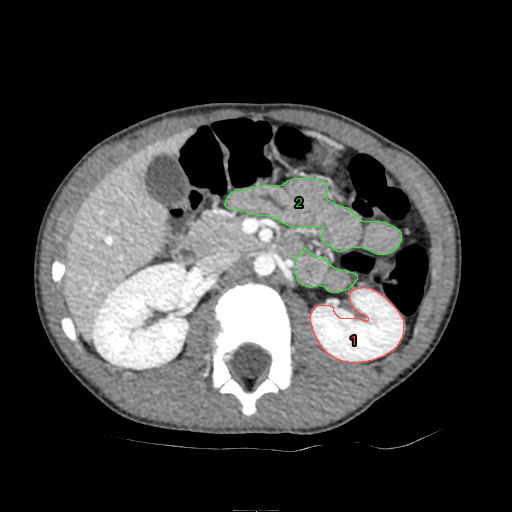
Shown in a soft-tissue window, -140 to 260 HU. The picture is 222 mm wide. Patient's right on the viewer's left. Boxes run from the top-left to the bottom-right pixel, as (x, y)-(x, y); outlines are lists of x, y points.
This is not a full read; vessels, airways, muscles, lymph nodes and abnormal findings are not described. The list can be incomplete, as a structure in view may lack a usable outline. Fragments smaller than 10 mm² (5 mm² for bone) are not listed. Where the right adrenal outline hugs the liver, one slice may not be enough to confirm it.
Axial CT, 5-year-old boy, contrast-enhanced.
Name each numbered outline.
1: left kidney
2: small bowel
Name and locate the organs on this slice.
| Organ or tissue | Where |
|---|---|
| Vertebral canal | (231, 345)-(267, 377) |
| Liver | outline (190, 128) (195, 130) (183, 140) (177, 154) (156, 153) (143, 173) (148, 196) (166, 212) (163, 246) (107, 293) (93, 320) (89, 342) (78, 329) (66, 300) (66, 245) (76, 215) (90, 192) (116, 166) (146, 146); area 21.0 cm² |
| Gallbladder | (145, 154)-(188, 206); area 3.4 cm² |
| Stomach | (307, 142)-(340, 174); area 1.4 cm² |
| Pancreas | (189, 215)-(265, 254); area 3.6 cm² |
| Duodenum | (174, 240)-(205, 263); (280, 237)-(301, 256); area 1.8 cm² |
| Small bowel | outline (293, 178) (326, 182) (325, 196) (328, 200) (349, 208) (360, 220) (380, 221) (394, 226) (401, 232) (399, 245) (386, 254) (377, 254) (362, 247) (336, 251) (322, 241) (322, 227) (291, 227) (272, 216) (248, 213) (224, 205) (233, 191) (261, 185) (278, 186); outline (304, 248) (315, 256) (325, 258) (335, 268) (355, 273) (357, 275) (357, 279) (348, 289) (338, 292) (330, 292) (320, 285) (312, 287) (302, 285) (298, 282) (294, 273) (294, 258) (300, 255); area 15.0 cm² |
| Large bowel | outline (241, 116) (264, 120) (275, 127) (290, 126) (300, 130) (311, 138) (306, 162) (299, 166) (290, 164) (271, 139) (265, 147) (273, 161) (271, 178) (263, 183) (230, 189) (221, 197) (208, 197) (187, 237) (173, 246) (171, 257) (160, 257) (167, 240) (168, 210) (182, 206) (190, 192) (188, 178) (178, 159) (183, 143) (200, 124); outline (347, 151) (374, 156) (403, 188) (409, 197) (411, 207) (402, 220) (364, 219) (349, 206) (334, 178); outline (411, 243) (422, 245) (428, 253) (429, 260) (425, 293) (418, 309) (411, 316) (403, 314) (384, 293) (360, 281) (360, 275) (357, 272) (337, 265) (334, 260) (339, 254) (356, 249) (387, 257); area 30.0 cm² |
| Right kidney | outline (168, 263) (180, 264) (186, 270) (177, 305) (170, 311) (155, 310) (142, 326) (145, 328) (161, 319) (186, 320) (188, 330) (182, 349) (170, 362) (145, 370) (108, 362) (96, 349) (92, 337) (105, 300) (134, 274); area 14.0 cm² |
| Left kidney | outline (360, 287) (377, 291) (397, 309) (403, 319) (403, 334) (397, 346) (383, 356) (361, 362) (342, 361) (329, 355) (319, 344) (312, 330) (310, 314) (316, 305) (330, 305) (341, 318) (360, 318) (366, 321) (368, 318) (357, 312) (349, 299) (349, 293); area 9.1 cm² |
| Bone | (52, 262)-(65, 280); (62, 318)-(75, 339); outline (248, 283) (271, 288) (283, 305) (290, 328) (291, 367) (289, 384) (283, 389) (279, 387) (276, 392) (263, 393) (255, 400) (255, 411) (249, 415) (243, 412) (242, 403) (235, 395) (222, 393) (219, 387) (214, 386) (213, 378) (213, 360) (217, 348) (214, 340) (222, 330) (215, 310) (225, 294) (238, 285) with a hole (245, 341) (259, 344) (272, 357) (268, 378) (250, 394) (230, 378) (223, 361) (226, 352) |
| Body surface (skin) | outline (279, 103) (315, 106) (351, 118) (413, 154) (439, 181) (455, 213) (461, 248) (459, 288) (445, 330) (429, 356) (410, 376) (350, 421) (322, 433) (211, 435) (161, 429) (132, 421) (105, 405) (71, 373) (44, 330) (35, 297) (34, 258) (46, 208) (62, 180) (89, 150) (134, 123) (189, 106) |